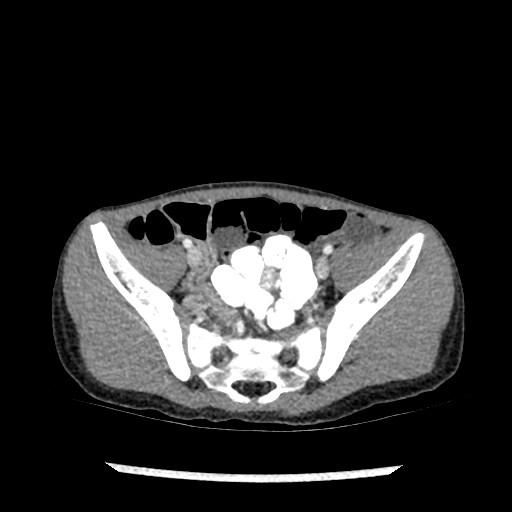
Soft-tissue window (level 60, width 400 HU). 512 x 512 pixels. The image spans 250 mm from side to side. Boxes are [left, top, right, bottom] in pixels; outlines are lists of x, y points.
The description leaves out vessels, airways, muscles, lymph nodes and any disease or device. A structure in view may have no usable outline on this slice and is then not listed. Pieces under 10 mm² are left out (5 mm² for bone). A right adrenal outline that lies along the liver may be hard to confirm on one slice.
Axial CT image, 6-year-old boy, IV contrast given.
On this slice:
The small intestine is at outline 240,196 266,196 307,206 355,210 380,226 381,238 372,247 337,242 325,244 314,260 318,282 316,290 296,312 293,324 282,329 270,329 263,321 253,319 243,305 234,307 223,300 210,280 213,268 221,259 211,238 214,204 218,200. Large intestine: outline 167,201 211,204 208,233 216,259 207,276 207,282 222,302 237,311 238,317 231,325 223,323 209,310 204,297 189,287 190,272 201,260 199,249 190,239 181,237 176,229 175,240 172,243 155,247 126,234 126,224 134,215 155,207 163,211 162,204. Bones at outline 98,222 104,224 129,263 172,301 172,309 182,333 183,352 190,370 186,380 173,373 147,323 106,275 90,228; outline 193,323 215,333 227,342 233,339 252,338 283,343 279,352 272,358 280,367 290,369 296,367 308,377 299,388 282,392 274,400 261,403 258,400 277,385 273,381 263,379 264,376 259,371 249,371 244,374 246,379 237,379 230,384 232,389 249,401 235,401 225,392 209,387 200,373 211,365 220,370 237,354 225,343 221,343 210,350 208,364 203,367 194,365 187,346 189,327; outline 314,327 318,328 320,331 319,337 321,342 321,353 317,363 312,368 305,369 298,364 300,356 298,348 295,345 290,344 299,335 305,333; outline 417,233 423,234 423,241 407,279 359,329 335,371 327,379 320,379 317,372 326,348 326,331 336,305 349,291 371,277. The skin surface is at outline 228,182 278,183 308,188 413,216 433,226 451,250 463,292 463,346 459,363 450,377 426,393 378,405 337,421 307,426 183,420 112,405 87,394 62,364 52,329 56,270 70,234 87,215 103,207 150,200 199,185.